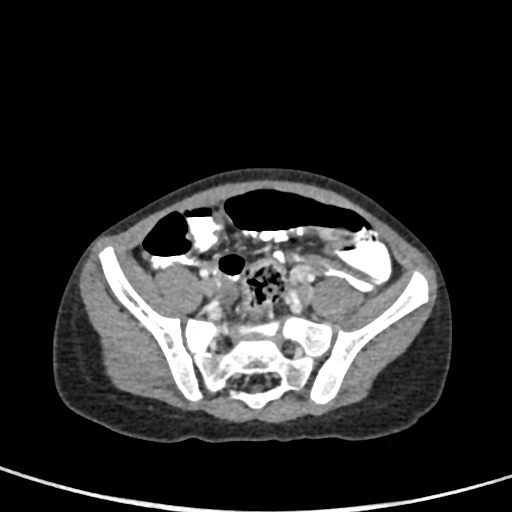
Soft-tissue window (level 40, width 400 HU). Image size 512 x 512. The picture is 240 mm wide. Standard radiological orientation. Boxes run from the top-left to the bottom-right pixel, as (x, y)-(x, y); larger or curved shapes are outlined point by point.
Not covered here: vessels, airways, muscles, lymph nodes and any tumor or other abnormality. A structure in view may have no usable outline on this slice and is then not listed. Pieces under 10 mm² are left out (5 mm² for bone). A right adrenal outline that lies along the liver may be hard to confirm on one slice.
Pediatric CT, axial slice, girl aged 3, with contrast.
Structures:
[{"structure": "large bowel", "location": ["outline (262, 187) (302, 193) (363, 215) (383, 237) (389, 250) (392, 270) (387, 282) (373, 292) (362, 293) (343, 277) (321, 274) (309, 263) (288, 264) (288, 249) (303, 254) (325, 252) (316, 235) (299, 235) (287, 241) (272, 242) (249, 237) (226, 224) (221, 243) (199, 255) (203, 262) (234, 252) (244, 255) (247, 264) (258, 258) (272, 257) (285, 270) (282, 299) (260, 319) (253, 320) (245, 314) (242, 304) (241, 276) (239, 295) (229, 308) (216, 295) (213, 277) (218, 271) (215, 268) (176, 264) (156, 271) (144, 261) (141, 243) (154, 223) (165, 214) (208, 206) (222, 198)"]},
{"structure": "bone", "location": ["outline (107, 247) (113, 249) (120, 269) (134, 291) (156, 313) (163, 317) (179, 319) (182, 345) (191, 358) (200, 398) (191, 400) (178, 387) (168, 361) (153, 334) (114, 293) (105, 276) (99, 256)", "outline (294, 317) (331, 329) (328, 347) (321, 354) (310, 357) (311, 369) (303, 384) (285, 390) (261, 407) (252, 407) (242, 399) (233, 397) (232, 393) (254, 395) (275, 389) (282, 383) (277, 371) (234, 372) (219, 389) (214, 391) (208, 387) (196, 363) (195, 353) (188, 346) (186, 327) (189, 320) (214, 325) (217, 331) (205, 351) (220, 358) (236, 347) (233, 334) (237, 328) (277, 323) (275, 346) (285, 359) (293, 361) (309, 356) (298, 341) (283, 334) (286, 321)", "outline (415, 272) (420, 273) (427, 282) (427, 300) (389, 324) (359, 349) (332, 398) (325, 403) (313, 400) (310, 394) (314, 382) (320, 369) (331, 356) (338, 333) (359, 330) (379, 317) (403, 293)"]},
{"structure": "body surface (skin)", "location": ["outline (242, 168) (287, 168) (338, 180) (390, 212) (435, 259) (451, 306) (451, 359) (437, 402) (408, 429) (367, 441) (319, 438) (251, 443) (194, 440) (158, 443) (122, 435) (93, 423) (71, 410) (60, 397) (52, 371) (54, 324) (66, 283) (90, 243) (118, 221) (195, 180)"]}]